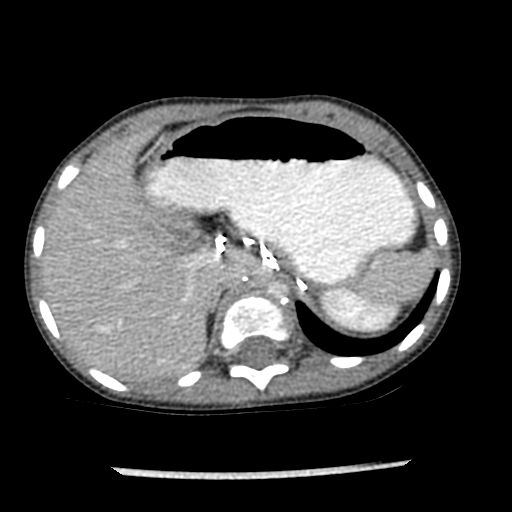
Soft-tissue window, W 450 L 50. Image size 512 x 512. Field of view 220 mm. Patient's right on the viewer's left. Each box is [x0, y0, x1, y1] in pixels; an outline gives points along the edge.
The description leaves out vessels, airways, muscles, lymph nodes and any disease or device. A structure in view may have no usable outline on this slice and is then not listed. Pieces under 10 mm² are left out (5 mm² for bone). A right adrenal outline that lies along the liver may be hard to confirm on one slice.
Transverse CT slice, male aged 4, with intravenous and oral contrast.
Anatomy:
| Structure | Location |
|---|---|
| Vertebral canal | [241, 336, 274, 368] |
| Left lung | outline 433,282 435,283 433,294 419,321 396,343 375,353 362,355 332,353 313,342 300,324 297,310 298,303 304,305 320,322 342,336 365,341 381,338 396,330 411,315; area 4.7 cm² |
| Liver | outline 156,125 161,125 161,128 141,147 133,163 135,182 149,214 175,232 210,241 218,253 228,246 243,248 257,256 265,264 267,272 261,276 242,276 210,294 203,312 203,354 194,366 164,378 131,379 94,367 66,343 44,281 44,241 59,195 89,159 111,142; area 55.6 cm² |
| Stomach | outline 248,114 301,116 354,134 390,167 407,192 418,218 413,238 403,245 377,249 352,284 323,287 286,268 269,243 235,226 224,211 179,211 159,205 147,196 142,188 144,174 154,152 171,135 204,120; area 55.9 cm² |
| Large bowel | outline 191,120 193,121 186,123 169,133 154,147 147,158 139,183 136,175 136,165 138,157 143,149 164,129 165,125; [404, 219, 428, 249]; area 1.6 cm² |
| Right adrenal | [210, 290, 223, 312] |
| Left kidney | [320, 289, 399, 331]; area 4.1 cm² |
| Bone | [33, 227, 44, 256]; [39, 300, 59, 337]; [58, 165, 78, 189]; [90, 369, 125, 390]; [178, 371, 200, 386]; [221, 296, 287, 348]; outline 274,364 283,364 286,365 288,368 283,373 277,373 273,375 262,389 257,387 246,377 235,377 230,374 230,371 233,366 243,365 259,371; [331, 357, 361, 368]; [398, 324, 424, 350]; [417, 182, 434, 207]; [434, 219, 447, 245]; [436, 269, 449, 303] |
| Body surface (skin) | outline 299,95 332,96 374,112 406,140 436,183 457,231 460,269 451,306 435,337 414,359 380,383 344,397 310,403 211,414 179,414 113,401 83,385 60,363 42,337 25,287 24,256 28,227 37,200 54,170 103,123 143,102 184,96 262,100 |